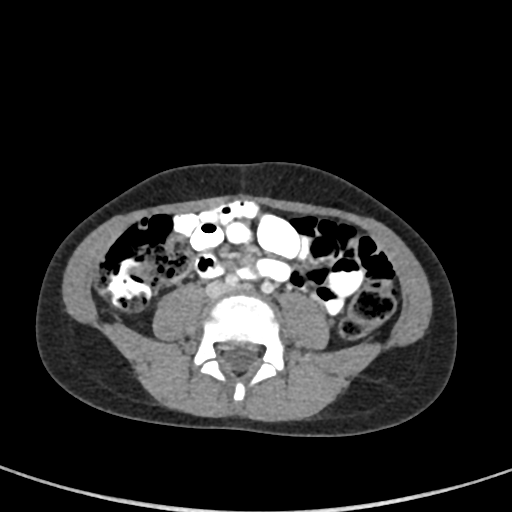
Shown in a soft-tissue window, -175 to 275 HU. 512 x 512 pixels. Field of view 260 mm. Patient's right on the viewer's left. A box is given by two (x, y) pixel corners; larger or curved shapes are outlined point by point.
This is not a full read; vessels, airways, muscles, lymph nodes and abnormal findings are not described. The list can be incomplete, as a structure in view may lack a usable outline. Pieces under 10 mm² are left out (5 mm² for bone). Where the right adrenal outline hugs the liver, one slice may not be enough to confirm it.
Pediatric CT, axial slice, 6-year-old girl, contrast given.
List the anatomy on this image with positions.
| Label | Position |
|---|---|
| Small intestine | outline (235, 199) (252, 200) (279, 213) (326, 216) (355, 225) (373, 238) (390, 258) (399, 278) (397, 290) (383, 279) (367, 279) (342, 309) (330, 317) (306, 292) (279, 283) (244, 280) (235, 271) (211, 279) (197, 277) (194, 266) (198, 252) (183, 234) (175, 231) (174, 216) (205, 210); 38.1 cm² |
| Large intestine | outline (156, 212) (172, 215) (173, 231) (182, 235) (196, 251) (194, 263) (182, 279) (160, 288) (144, 311) (122, 313) (96, 292) (93, 273) (108, 246) (124, 228) (136, 218); (338, 280)-(397, 339); 23.7 cm² |
| Bones | outline (241, 295) (256, 298) (269, 307) (273, 314) (272, 320) (277, 324) (278, 338) (282, 346) (283, 367) (280, 370) (277, 369) (274, 375) (254, 383) (251, 382) (253, 378) (265, 362) (263, 357) (267, 348) (262, 343) (236, 339) (215, 341) (212, 344) (214, 357) (200, 364) (194, 361) (204, 336) (204, 326) (214, 319) (213, 309) (223, 299); (201, 360)-(224, 379); (234, 383)-(244, 400) |
| Skin surface | outline (255, 162) (303, 164) (346, 180) (398, 215) (435, 254) (453, 295) (456, 349) (443, 389) (418, 414) (377, 431) (334, 437) (179, 427) (129, 419) (97, 409) (67, 392) (46, 369) (36, 341) (38, 298) (52, 257) (75, 227) (121, 193) (165, 170) (193, 164) |